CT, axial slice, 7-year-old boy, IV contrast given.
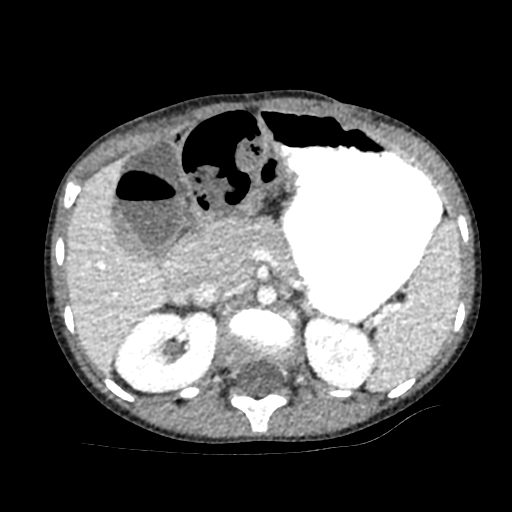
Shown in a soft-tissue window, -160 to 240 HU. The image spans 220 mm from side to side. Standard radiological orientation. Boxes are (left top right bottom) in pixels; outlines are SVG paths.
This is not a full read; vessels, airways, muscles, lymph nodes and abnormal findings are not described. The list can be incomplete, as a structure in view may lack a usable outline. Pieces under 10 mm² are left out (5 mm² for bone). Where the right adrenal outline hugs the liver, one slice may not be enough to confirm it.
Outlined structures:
| Label | Position |
|---|---|
| Liver | outline M118 159L121 164L108 212L112 239L126 255L158 272L165 286V298L160 306L139 318L122 336L112 357V374L108 376L87 353L77 330L66 269L67 230L87 180Z; outline M382 138L404 150L436 178L447 197L451 209V215L448 212L445 199L438 185L430 175L417 163L400 153Z |
| Large bowel | outline M234 108L247 110L257 118L276 151L281 173L287 177L282 189L273 195L261 187H252L237 206V213L214 219L197 229L188 240L176 242L157 266L126 252L116 241L111 224L112 202L120 174L123 171L146 170L178 183L182 171L170 134L204 116Z |
| Right kidney | outline M200 311L207 312L214 319L216 339L209 368L198 381L171 391L149 392L132 387L121 377L115 364L116 353L123 339L139 321L155 313L187 317Z |
| Gallbladder | outline M159 141H165L173 147L180 169L179 177L176 181H173L152 169L139 167L124 169L122 167L123 162L127 156Z |
| Duodenum | outline M180 243L186 246L184 268L189 276L201 280L216 279L223 285L221 295L208 306L176 304L170 297L163 273V262L166 254Z |
| Pancreas | outline M230 217L247 222L259 219L276 222L289 250L295 276L278 266L263 247L253 249V272L240 283L227 285L218 277H199L189 273L186 260L192 238L207 225Z |
| Small bowel | outline M256 188L265 191L269 195V197L264 207L257 216L251 219H246L239 215V207L247 199L252 190Z |
| Vertebral canal | outline M256 364H266L276 370L278 375V384L273 391L266 394L258 395L249 392L244 387L242 382L244 373L248 368Z |
| Stomach | outline M259 108L332 114L346 127L358 126L423 171L441 197L442 217L409 278L357 323L321 313L306 297L305 280L296 270L281 226L293 181L282 170L279 152L258 116Z |
| Left kidney | outline M314 317L344 322L367 336L375 352L376 362L371 375L361 386L353 389L335 387L321 379L312 369L304 354V336L307 323Z |
| Spleen | outline M446 219L451 220L455 227L460 249L459 291L449 333L434 356L415 374L383 391H370L367 384L378 361L375 333L402 307L406 289Z |
| Bone | (56 241 63 262); (64 184 79 205); (64 308 73 329); (106 380 131 400); (182 388 197 397); outline M247 309L267 310L286 320L293 331L290 343L273 351L233 333L230 329V321L236 314Z; outline M269 395L280 396L284 399V402L271 413L267 420L266 428L263 431H256L253 429L247 416L233 404L232 400L235 396H246L255 400H259Z; (333 390 348 397); (390 380 413 396); (454 306 463 328); (458 218 467 238) |
| Body surface (skin) | outline M283 90L312 92L385 114L416 130L447 159L468 196L479 236L481 293L473 331L448 372L422 398L400 413L355 433L313 442L236 444L191 443L164 437L124 419L96 399L80 381L56 339L48 314L44 277L46 231L54 197L75 160L98 138L121 124L195 98Z |